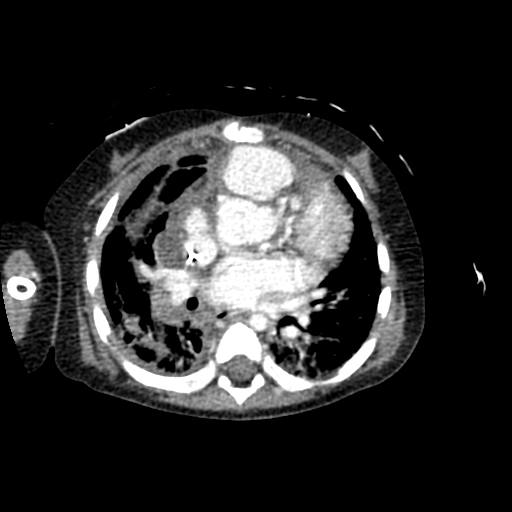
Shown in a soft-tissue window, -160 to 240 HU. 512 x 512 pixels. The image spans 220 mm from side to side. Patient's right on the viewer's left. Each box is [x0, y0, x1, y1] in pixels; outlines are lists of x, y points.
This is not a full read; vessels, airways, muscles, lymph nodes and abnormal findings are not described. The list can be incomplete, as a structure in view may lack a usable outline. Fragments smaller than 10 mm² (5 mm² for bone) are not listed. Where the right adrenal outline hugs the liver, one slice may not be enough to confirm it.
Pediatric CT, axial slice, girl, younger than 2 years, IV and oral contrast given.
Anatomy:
| Organ or tissue | Where |
|---|---|
| Right lung | outline 191,153 205,157 205,173 171,212 155,242 156,263 149,274 153,285 153,305 158,315 171,326 189,325 201,333 201,349 188,368 171,373 139,359 113,327 102,295 100,253 119,207 140,179 159,164 |
| Nipple region of the right breast | [108, 142, 140, 173] |
| Heart | outline 240,143 267,146 293,157 339,192 351,219 349,239 341,255 316,290 291,309 245,308 215,303 184,259 182,240 188,211 208,197 211,171 218,159 |
| Esophagus | [209, 306, 251, 322] |
| Spinal canal | [227, 355, 254, 380] |
| Left lung | outline 341,185 350,190 367,214 376,246 380,289 374,318 365,339 339,365 323,369 309,352 309,327 313,316 325,305 327,291 321,284 343,257 352,235 352,208 |
| Nipple region of the left breast | outline 363,145 367,146 372,153 371,165 375,180 381,191 379,193 370,193 359,173 346,160 346,156 348,154 358,152 |
| Skeleton | [7, 276, 35, 300]; [86, 260, 98, 294]; [93, 306, 110, 341]; [96, 194, 117, 235]; outline 124,361 127,361 153,374 167,377 187,376 205,368 211,361 214,364 214,374 200,388 189,392 177,392 146,385 138,381 125,368 123,363; [216, 322, 261, 362]; outline 258,374 263,378 263,384 258,387 240,404 227,390 218,384 219,378 221,376 225,376 229,380 230,385 233,388 249,388 252,385 253,379; [226, 123, 261, 143]; outline 266,356 269,356 274,364 288,374 303,379 311,383 312,385 303,389 292,391 283,388 264,369 263,363; outline 373,338 375,339 373,349 364,361 353,372 339,381 324,383 337,376 341,368 367,341; [345, 172, 363, 201]; [378, 244, 389, 272]; [378, 287, 390, 317] |
| Outer skin contour | outline 183,108 239,114 272,111 313,114 355,133 389,166 403,192 417,232 425,286 420,336 406,361 392,375 371,387 308,411 267,419 224,420 161,411 120,399 92,389 50,365 33,364 24,358 1,305 1,227 37,217 77,165 116,129 144,116 |